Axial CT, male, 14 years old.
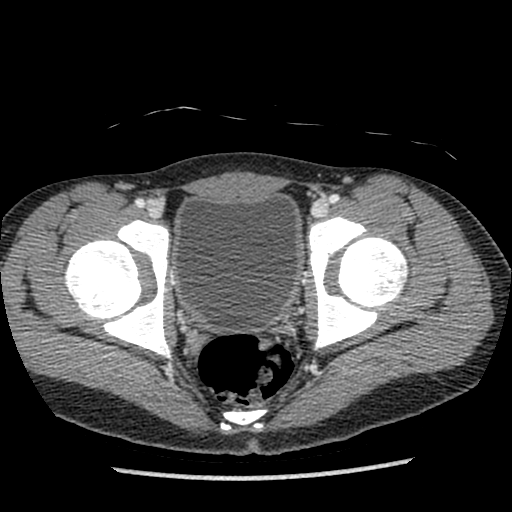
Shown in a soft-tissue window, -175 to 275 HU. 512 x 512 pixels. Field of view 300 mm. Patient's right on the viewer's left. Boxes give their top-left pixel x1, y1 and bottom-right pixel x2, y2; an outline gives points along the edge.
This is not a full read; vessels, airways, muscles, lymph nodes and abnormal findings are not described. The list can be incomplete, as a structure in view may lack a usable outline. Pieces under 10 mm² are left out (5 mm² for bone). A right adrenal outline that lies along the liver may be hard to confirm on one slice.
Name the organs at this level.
Right femoral head, urinary bladder, rectum and left femoral head.
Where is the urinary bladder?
Outline [274, 193, 288, 195, 298, 209, 303, 266, 295, 297, 285, 315, 270, 328, 253, 332, 209, 329, 182, 305, 176, 293, 172, 256, 178, 210, 186, 199, 195, 196, 245, 199].
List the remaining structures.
- Right femoral head: outline [97, 240, 115, 242, 130, 252, 140, 286, 135, 302, 118, 315, 108, 318, 96, 317, 82, 309, 71, 296, 66, 284, 70, 258, 83, 245]
- Rectum: outline [220, 335, 267, 336, 285, 341, 298, 358, 293, 381, 278, 397, 259, 407, 237, 408, 220, 403, 202, 386, 194, 368, 200, 346]
- Left femoral head: outline [372, 238, 385, 240, 398, 250, 405, 260, 407, 274, 396, 295, 378, 305, 366, 306, 355, 301, 346, 292, 340, 281, 340, 274, 344, 256, 349, 247]
- Other bones: outline [136, 220, 161, 226, 168, 233, 163, 329, 169, 357, 111, 335, 103, 326, 137, 307, 150, 303, 158, 292, 150, 256, 135, 249, 117, 235, 120, 228]; x1=221 y1=423 x2=230 y2=429; outline [262, 409, 265, 410, 265, 412, 262, 415, 253, 421, 245, 424, 231, 421, 224, 416, 225, 412, 249, 412]; x1=254 y1=424 x2=262 y2=428; outline [338, 217, 362, 225, 365, 231, 328, 254, 322, 280, 324, 289, 329, 296, 342, 297, 361, 310, 374, 311, 376, 319, 354, 335, 317, 348, 318, 297, 310, 263, 309, 235, 314, 225]
- Outer skin contour: outline [224, 152, 274, 154, 330, 166, 386, 168, 438, 186, 462, 203, 486, 229, 511, 267, 510, 298, 493, 350, 476, 383, 457, 397, 414, 417, 337, 443, 271, 456, 196, 455, 146, 447, 94, 433, 60, 417, 30, 376, 1, 299, 1, 218, 23, 197, 54, 182, 101, 174, 145, 172, 186, 158]